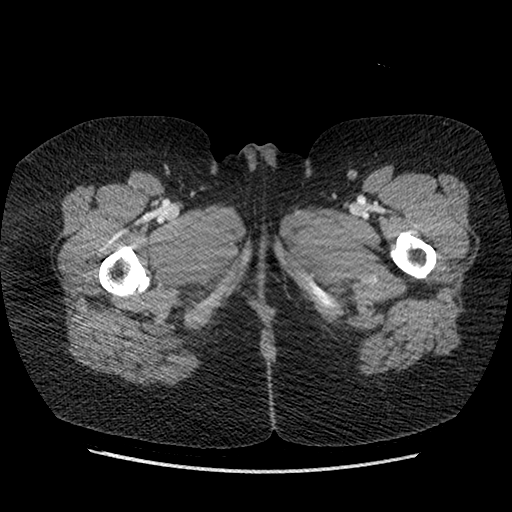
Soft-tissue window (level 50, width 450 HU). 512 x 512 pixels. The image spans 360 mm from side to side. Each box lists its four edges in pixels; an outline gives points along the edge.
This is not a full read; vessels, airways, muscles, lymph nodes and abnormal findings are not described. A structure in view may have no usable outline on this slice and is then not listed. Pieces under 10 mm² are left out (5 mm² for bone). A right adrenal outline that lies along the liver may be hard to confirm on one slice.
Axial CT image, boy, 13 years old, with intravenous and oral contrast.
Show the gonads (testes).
At left=244, top=148, right=256, bottom=164; left=263, top=147, right=275, bottom=165.
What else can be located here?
Right proximal femur: left=99, top=247, right=148, bottom=296
Left proximal femur: left=391, top=233, right=435, bottom=277
Other bones: outline (311, 284) (315, 285) (326, 293) (332, 299) (332, 304) (326, 305) (319, 301) (313, 292)
Outer skin contour: outline (398, 114) (443, 116) (473, 128) (491, 157) (510, 217) (510, 294) (499, 332) (475, 386) (448, 421) (399, 441) (352, 447) (307, 447) (271, 437) (246, 447) (201, 450) (106, 435) (69, 423) (54, 412) (24, 363) (1, 294) (1, 217) (14, 173) (28, 153) (61, 132) (89, 120) (112, 116) (167, 116) (199, 127) (218, 156) (226, 156) (254, 144) (301, 154) (321, 134) (341, 122)